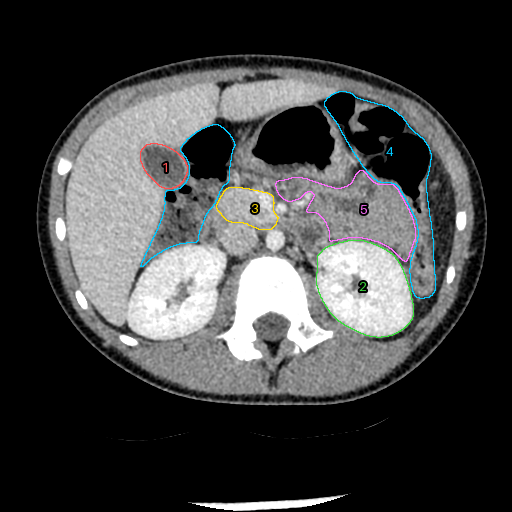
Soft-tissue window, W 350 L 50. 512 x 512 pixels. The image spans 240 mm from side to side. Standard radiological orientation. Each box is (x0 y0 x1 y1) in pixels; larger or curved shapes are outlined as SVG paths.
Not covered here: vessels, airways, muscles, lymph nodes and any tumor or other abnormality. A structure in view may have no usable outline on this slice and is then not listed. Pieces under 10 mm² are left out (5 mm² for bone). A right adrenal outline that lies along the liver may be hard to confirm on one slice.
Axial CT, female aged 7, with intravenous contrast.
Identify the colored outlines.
1: gallbladder
2: left kidney
3: pancreas
4: large intestine
5: small intestine
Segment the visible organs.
Liver at outline M272 79L304 80L336 89L317 100L294 101L255 119L237 122L218 119L206 123L187 134L176 147L156 140L147 141L140 147L139 165L149 180L162 190L163 197L157 221L135 268L123 322L120 326L111 324L84 293L70 252L66 189L79 150L104 121L152 96L208 83L223 91L233 84Z; about 45.1 cm² on this slice. Right kidney: outline M185 245L208 246L226 255L223 277L216 287L217 303L212 316L198 329L172 339L154 340L134 332L127 323V310L138 279L155 258Z; about 15.6 cm² on this slice. Gallbladder: (140 143 187 188); about 3.5 cm² on this slice. Large intestine: outline M212 124L223 127L235 144L228 182L206 214L196 242L171 246L140 266L162 217L165 191L179 188L188 177L189 165L180 147L196 131Z; outline M338 91L350 92L358 98L393 109L429 147L431 159L426 191L435 274V290L429 297H416L410 282V260L418 236L416 220L395 184L377 181L366 171L327 111L324 101Z; about 31.2 cm² on this slice. Duodenum at (201 210 224 246); (278 215 327 258); about 4.2 cm² on this slice. The pancreas is at (216 187 278 229); about 4.4 cm² on this slice. Stomach: outline M298 103H315L332 120L351 161L349 181L333 185L305 175L272 177L237 167L235 154L238 147L270 114Z; about 14.8 cm² on this slice. Spinal canal: (254 311 288 341). Small intestine: outline M359 170L378 184H393L407 205L415 227V239L406 261L387 246L370 239L348 237L330 241L324 220L317 213L306 211L314 195L308 191L298 199L287 201L278 194L275 186L278 180L302 177L340 188L349 184Z; about 14.1 cm² on this slice. Left kidney at outline M347 240L376 244L392 253L400 263L413 303L412 319L400 331L381 337L365 335L338 321L322 301L316 285L317 255L325 247Z; about 16.3 cm² on this slice. Skeleton: (55 218 66 240); (58 159 71 174); (76 290 87 308); (120 335 137 345); outline M268 256L283 259L291 265L306 293L309 316L317 326L332 334L305 351L300 348L295 352L296 343L287 337L290 321L283 314L270 310L252 322L256 336L252 342L253 347L261 356L241 360L230 351L228 342L219 336L234 323L243 271L252 260Z; (447 267 454 282); (456 212 465 229). Outer skin contour at outline M227 54L316 58L387 78L414 92L436 109L461 139L475 164L485 200L486 237L474 291L440 344L413 370L379 391L358 399L323 405H246L177 395L139 379L98 351L68 318L50 285L38 244L36 210L44 166L68 123L94 96L128 76L181 60Z.